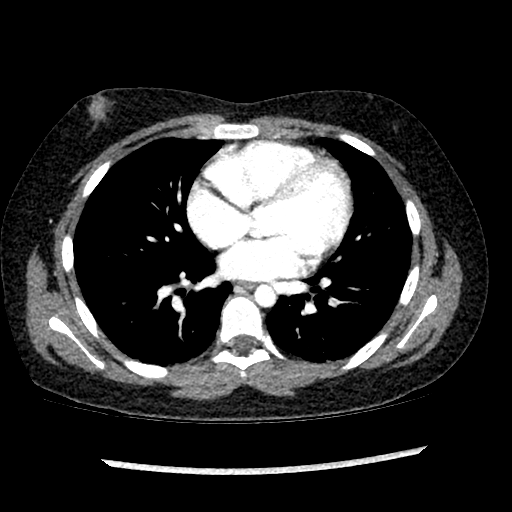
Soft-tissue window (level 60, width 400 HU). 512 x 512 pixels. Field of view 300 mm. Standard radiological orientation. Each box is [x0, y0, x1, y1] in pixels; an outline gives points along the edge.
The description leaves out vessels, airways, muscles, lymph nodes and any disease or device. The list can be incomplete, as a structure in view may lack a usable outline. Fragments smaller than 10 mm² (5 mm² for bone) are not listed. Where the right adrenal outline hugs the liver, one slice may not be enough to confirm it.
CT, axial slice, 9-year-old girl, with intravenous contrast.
On this slice:
- Right lung: outline 166,138 215,140 219,143 217,150 197,170 184,204 186,224 215,267 199,280 187,277 182,270 176,281 162,283 155,290 155,302 149,310 158,312 162,301 167,298 177,315 175,340 184,344 182,325 188,314 185,300 189,295 206,289 216,290 224,283 228,283 230,289 222,292 226,297 219,310 217,328 207,346 195,355 189,353 183,360 178,358 162,364 143,361 125,353 100,326 76,276 74,237 90,195 109,171 143,146 with a hole 180,173 184,175 181,210 175,203 with a hole 172,221 182,224 183,234 173,229 with a hole 146,233 157,237 162,242 160,246 149,242 145,238
- Right breast: [86, 93, 115, 132]
- Heart: outline 249,139 289,140 316,146 329,153 349,178 352,206 343,237 331,255 305,277 255,280 233,275 219,265 190,226 188,198 202,167 221,148
- Vertebral canal: [232, 333, 252, 351]
- Esophagus: [236, 281, 255, 290]
- Left lung: outline 325,138 366,154 382,168 403,205 411,233 411,250 401,290 384,323 349,354 334,359 322,351 324,359 313,361 283,349 270,334 266,319 281,298 296,295 303,299 299,310 301,316 311,316 320,311 315,299 318,295 323,295 325,302 335,310 341,304 361,305 357,299 336,297 335,291 330,289 331,277 321,273 344,257 343,242 356,211 352,178 346,166 321,143 with a hole 368,220 370,223 362,239 351,246 with a hole 344,285 372,289 353,292 346,290 with a hole 302,321 307,323 300,327 300,334 308,348 302,340 295,340 293,329
- Left breast: [391, 118, 399, 132]
- Bone: outline 52,317 56,317 62,321 85,349 103,364 103,367 98,367 87,356 79,345 67,334 52,329 48,322; [61, 237, 73, 270]; outline 76,298 78,298 85,305 93,317 96,326 97,336 95,336 81,320 77,312 75,301; outline 107,162 109,163 105,173 92,190 88,194 84,195 84,188 91,175 100,166; [125, 361, 166, 378]; [213, 124, 258, 138]; outline 259,349 262,349 267,352 269,358 266,360 253,363 243,370 231,363 216,362 213,359 220,352 225,350 238,357 248,357 255,350; outline 236,297 247,298 258,309 262,334 269,337 271,343 282,356 281,357 277,356 268,349 264,342 254,335 239,333 226,342 221,340 220,333 222,330 223,310 227,304; [341, 134, 373, 154]; outline 383,334 385,335 383,341 368,358 354,367 344,368 351,358 361,348; outline 432,295 434,295 437,300 435,309 421,320 403,346 398,347 397,345 416,322 422,312 426,301; outline 415,267 417,267 418,269 418,280 416,287 409,301 406,304 404,304 400,301 401,294 408,276; [406, 201, 420, 233]
- Body surface (skin): outline 134,87 184,90 236,102 254,102 317,90 352,90 383,96 406,109 434,138 457,174 475,209 485,241 488,263 485,305 477,329 459,358 429,385 381,407 348,415 271,423 184,423 141,419 83,405 40,386 22,358 1,297 1,216 35,151 76,103 102,90